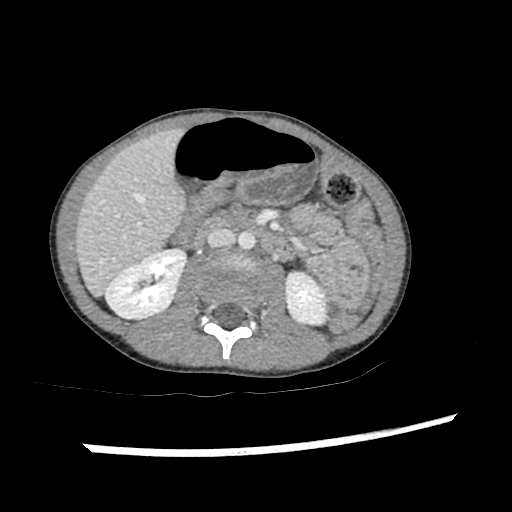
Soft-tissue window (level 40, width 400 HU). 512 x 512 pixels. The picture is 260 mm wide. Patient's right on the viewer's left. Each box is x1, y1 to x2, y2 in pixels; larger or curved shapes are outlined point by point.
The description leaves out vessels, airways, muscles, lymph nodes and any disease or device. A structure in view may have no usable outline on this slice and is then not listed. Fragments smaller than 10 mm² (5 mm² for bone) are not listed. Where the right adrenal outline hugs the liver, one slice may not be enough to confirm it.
Axial CT image, 5 y, female, IV contrast given.
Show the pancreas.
Outline [229, 209, 242, 209, 251, 211, 255, 216, 254, 223, 250, 227, 241, 227, 232, 224, 225, 217, 216, 214, 216, 212]; 1.3 cm².
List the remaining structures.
- Liver: outline [167, 128, 183, 128, 172, 155, 173, 177, 185, 196, 183, 215, 161, 246, 121, 268, 109, 280, 103, 293, 95, 296, 82, 277, 76, 250, 81, 206, 97, 178, 118, 152, 144, 136]; 29.4 cm²
- Gallbladder: x1=175 y1=173 x2=201 y2=192
- Duodenum: outline [207, 217, 223, 218, 228, 222, 229, 225, 226, 227, 218, 227, 213, 229, 206, 236, 203, 246, 200, 249, 195, 250, 192, 248, 195, 233, 201, 222]; outline [255, 227, 261, 228, 283, 238, 281, 245, 275, 252, 271, 253, 266, 251, 261, 246, 254, 235, 252, 229]; 2.8 cm²
- Small intestine: outline [230, 115, 253, 118, 271, 128, 303, 138, 315, 148, 319, 159, 318, 174, 304, 200, 336, 216, 345, 233, 360, 243, 369, 263, 370, 285, 354, 312, 338, 309, 328, 314, 328, 298, 322, 286, 309, 273, 279, 259, 278, 251, 286, 239, 302, 251, 310, 251, 283, 211, 273, 206, 251, 207, 244, 204, 238, 199, 236, 183, 229, 175, 205, 182, 175, 171, 174, 153, 182, 134, 194, 124]; 39.8 cm²
- Large intestine: outline [223, 177, 228, 177, 233, 181, 235, 192, 234, 199, 217, 207, 199, 222, 193, 233, 190, 243, 191, 247, 189, 249, 169, 244, 170, 238, 184, 217, 187, 196]; outline [323, 153, 344, 165, 360, 183, 373, 208, 387, 249, 385, 271, 373, 305, 354, 328, 339, 334, 329, 330, 331, 315, 338, 311, 353, 314, 358, 310, 370, 291, 372, 270, 369, 256, 361, 241, 348, 234, 341, 212, 326, 203, 322, 197, 318, 179]; 17.2 cm²
- Right kidney: outline [172, 248, 184, 251, 186, 258, 168, 307, 141, 319, 129, 319, 118, 315, 105, 299, 106, 288, 112, 279, 125, 268, 146, 257]; 10.1 cm²
- Left kidney: outline [291, 271, 306, 273, 322, 289, 327, 303, 327, 319, 324, 324, 314, 325, 303, 323, 295, 320, 289, 314, 285, 301, 284, 285, 286, 276]; 4.8 cm²
- Bones: outline [204, 317, 207, 319, 207, 323, 214, 323, 223, 330, 229, 332, 242, 326, 251, 329, 252, 322, 254, 323, 254, 327, 249, 337, 238, 338, 232, 344, 229, 356, 225, 359, 223, 356, 223, 347, 220, 341, 213, 334, 209, 334, 204, 330, 205, 324, 202, 323, 202, 318]
- Skin surface: outline [180, 110, 210, 110, 231, 116, 274, 113, 293, 118, 343, 146, 387, 184, 407, 223, 410, 267, 395, 315, 367, 347, 333, 366, 289, 377, 175, 372, 150, 367, 126, 356, 97, 335, 73, 311, 58, 285, 50, 254, 50, 225, 62, 191, 76, 170, 96, 152, 140, 124]